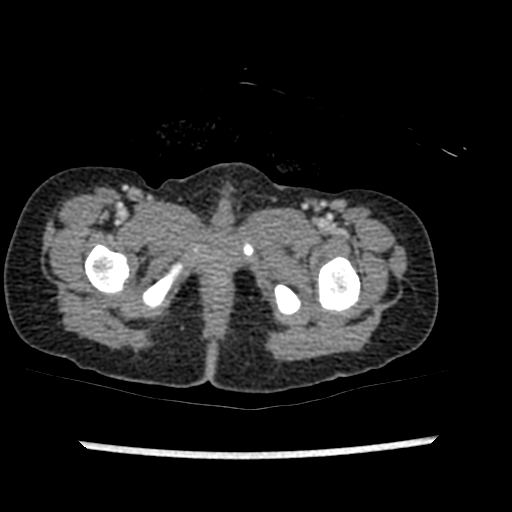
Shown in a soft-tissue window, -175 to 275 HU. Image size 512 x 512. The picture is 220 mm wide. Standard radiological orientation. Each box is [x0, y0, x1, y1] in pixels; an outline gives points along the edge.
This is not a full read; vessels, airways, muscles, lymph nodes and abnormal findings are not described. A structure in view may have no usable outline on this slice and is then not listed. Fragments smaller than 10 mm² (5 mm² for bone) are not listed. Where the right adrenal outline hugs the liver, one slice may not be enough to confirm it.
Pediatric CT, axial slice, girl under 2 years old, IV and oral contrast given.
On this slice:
Right proximal femur: [86, 246, 127, 290]. The rectum is at [207, 269, 227, 302]. Left proximal femur: [319, 258, 357, 309]. Other bones: outline 176,265 181,266 162,301 158,305 153,307 148,305 143,299 143,294 159,280 167,276; [244, 244, 253, 255]; [275, 284, 300, 314]. Skin surface at outline 222,162 253,166 272,182 287,187 305,187 333,194 352,188 371,190 390,196 410,208 427,233 437,272 437,311 424,340 402,357 365,373 291,391 252,392 216,388 209,381 197,387 158,387 119,381 45,353 18,334 1,304 4,298 1,256 24,205 43,182 72,168 111,166 138,174 149,187 156,189 165,180 184,179.